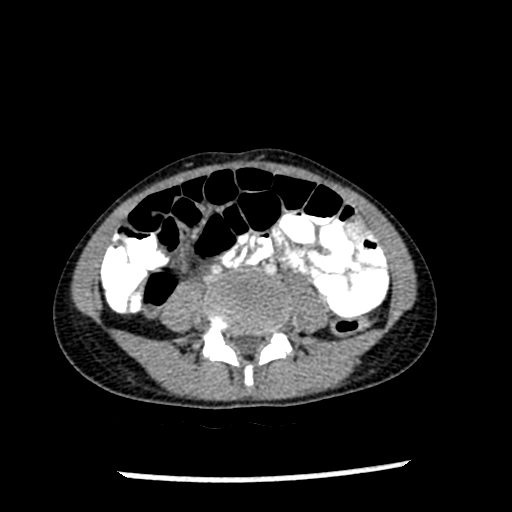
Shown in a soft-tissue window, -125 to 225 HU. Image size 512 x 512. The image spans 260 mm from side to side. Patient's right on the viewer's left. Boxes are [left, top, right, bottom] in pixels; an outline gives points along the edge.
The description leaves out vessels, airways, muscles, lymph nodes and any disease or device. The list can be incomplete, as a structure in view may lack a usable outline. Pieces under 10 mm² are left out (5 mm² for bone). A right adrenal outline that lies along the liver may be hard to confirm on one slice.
Axial CT image, 7 y, female, IV and oral contrast given.
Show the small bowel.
Outline 240,164 313,178 345,196 361,215 385,255 389,282 382,301 364,313 342,316 329,306 304,276 286,271 272,256 239,268 228,268 211,260 200,264 181,281 167,304 152,319 141,309 127,313 115,311 103,289 100,268 114,230 130,206 140,196 158,187 208,170.
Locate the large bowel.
At [330, 317, 369, 337].
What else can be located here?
- Bone: outline 216,316 220,317 221,320 226,324 226,326 220,330 220,333 225,344 233,350 238,362 237,365 233,365 218,360 212,361 203,353 205,345 204,336 212,326 211,318; [245, 365, 252, 385]; outline 275,333 281,333 286,337 291,347 291,350 287,352 284,357 272,359 261,364 259,362 261,351 271,342 270,340
- Body surface (skin): outline 259,149 286,150 315,161 367,192 404,227 422,254 435,289 435,326 422,354 400,374 368,389 288,407 196,409 161,405 121,397 89,381 65,357 53,324 56,287 79,240 110,205 162,167 198,153 237,153